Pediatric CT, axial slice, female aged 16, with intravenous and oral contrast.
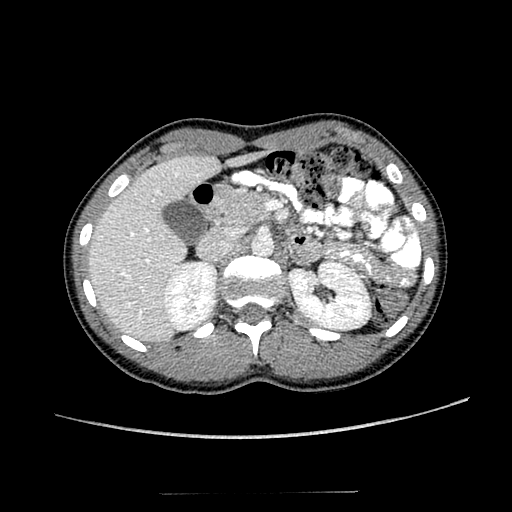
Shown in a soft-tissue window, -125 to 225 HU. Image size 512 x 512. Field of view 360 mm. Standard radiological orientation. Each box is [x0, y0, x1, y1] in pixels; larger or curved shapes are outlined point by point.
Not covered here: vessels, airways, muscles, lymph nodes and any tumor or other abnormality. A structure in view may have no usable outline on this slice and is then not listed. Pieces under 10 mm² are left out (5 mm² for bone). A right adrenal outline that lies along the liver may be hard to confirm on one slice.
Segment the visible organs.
- Liver: outline 261,151 263,153 256,157 225,165 203,177 182,196 167,201 159,211 162,222 184,247 181,260 161,287 161,304 172,329 171,336 160,341 147,341 117,327 100,304 89,271 92,236 107,208 144,172 160,162 210,155 222,163
- Gallbladder: [162, 198, 208, 244]
- Right kidney: outline 187,261 205,261 215,266 217,276 216,302 212,314 206,321 191,329 178,331 170,322 164,308 163,289 171,273
- Duodenum: [188, 182, 232, 212]
- Pancreas: [225, 192, 268, 220]
- Small intestine: outline 243,169 292,185 301,204 314,211 337,203 346,176 383,184 395,198 394,216 409,217 418,230 420,263 414,283 405,288 366,280 351,265 333,257 322,257 308,264 295,262 288,251 288,240 296,230 366,244 367,228 360,222 345,222 338,227 303,222 283,193 261,186 232,183 232,175
- Spinal canal: [241, 303, 264, 324]
- Large intestine: outline 332,142 342,142 364,152 376,164 379,177 364,179 344,174 339,180 335,201 328,202 320,209 307,207 293,182 269,176 262,165 262,158 277,149 297,149 312,153; [371, 282, 408, 327]
- Left kidney: outline 323,260 333,260 345,265 353,270 365,285 371,303 371,314 362,326 346,331 328,329 307,317 299,308 291,290 288,272 302,267 316,273
- Bones: [79, 224, 92, 244]; [83, 280, 96, 305]; outline 122,175 125,175 128,179 127,184 119,193 114,196 111,196 108,193 110,187 115,180; outline 123,335 127,335 139,341 145,346 145,351 136,350 127,345 121,338; [194, 323, 213, 338]; [224, 256, 280, 278]; outline 254,295 257,297 267,298 269,300 272,298 272,304 268,307 263,307 254,301 249,301 237,307 233,305 230,301 235,301 246,296 252,297; outline 264,320 267,320 271,324 271,326 264,331 259,337 257,352 254,353 249,336 243,332 237,331 235,325 241,322 254,326; [310, 327, 339, 340]; outline 403,316 407,318 404,326 395,334 391,336 386,335 385,333 387,330; [386, 164, 401, 183]; [411, 203, 426, 221]; [423, 258, 434, 283]
- Skin surface: outline 324,112 350,116 382,134 416,170 437,203 447,242 447,269 439,303 418,340 378,375 345,389 321,393 293,391 256,382 218,395 193,395 144,383 118,368 84,331 70,303 64,279 64,242 68,225 93,184 135,142 170,122 207,118 235,124 266,124